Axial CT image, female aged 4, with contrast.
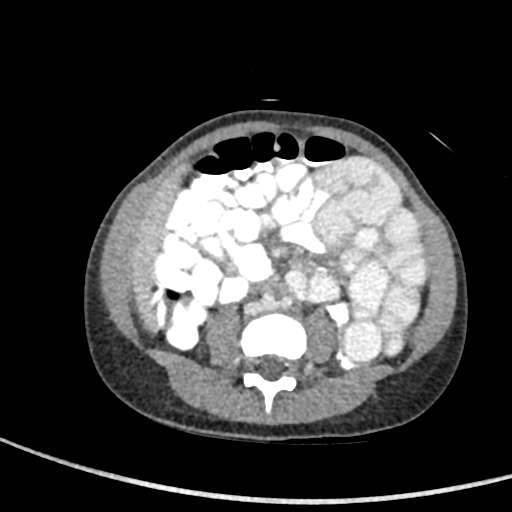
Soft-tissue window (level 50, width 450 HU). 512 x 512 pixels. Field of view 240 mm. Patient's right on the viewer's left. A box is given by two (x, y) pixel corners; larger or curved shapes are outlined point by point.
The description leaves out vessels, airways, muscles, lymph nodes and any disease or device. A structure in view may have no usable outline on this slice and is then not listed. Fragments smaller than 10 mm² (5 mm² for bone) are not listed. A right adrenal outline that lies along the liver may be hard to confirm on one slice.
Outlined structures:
[{"structure": "liver", "location": ["outline (184, 163) (185, 169) (157, 239) (151, 277) (156, 333) (151, 336) (142, 326) (134, 305) (129, 278) (130, 243) (138, 218) (152, 194) (175, 168)"]},
{"structure": "large intestine", "location": ["outline (156, 283) (171, 289) (188, 289) (197, 301) (211, 308) (211, 318) (199, 328) (198, 340) (192, 347) (186, 350) (175, 348) (159, 327) (153, 297) (153, 286)", "outline (253, 131) (324, 134) (341, 140) (346, 152) (342, 158) (323, 164) (282, 162) (274, 171) (257, 173) (233, 189) (238, 202) (235, 207) (229, 207) (217, 199) (200, 201) (191, 186) (192, 166) (197, 158) (223, 138)", "outline (291, 256) (300, 256) (319, 263) (332, 266) (340, 274) (344, 283) (340, 284) (329, 273) (321, 271) (309, 273) (299, 269) (291, 268) (287, 263) (287, 259)", "outline (339, 300) (345, 301) (350, 313) (349, 321) (343, 329) (342, 333) (342, 346) (344, 353) (353, 362) (361, 363) (369, 361) (372, 362) (370, 365) (353, 369) (345, 369) (339, 364) (337, 360) (337, 325) (330, 314) (322, 306) (324, 304) (335, 303)"]},
{"structure": "small intestine", "location": ["outline (354, 156) (369, 158) (390, 174) (401, 190) (403, 203) (417, 218) (422, 233) (426, 283) (420, 293) (421, 308) (404, 348) (396, 356) (361, 361) (349, 357) (344, 336) (352, 320) (352, 311) (346, 277) (332, 257) (316, 255) (297, 243) (283, 242) (276, 228) (266, 229) (258, 235) (277, 271) (262, 283) (254, 295) (232, 303) (205, 303) (190, 287) (171, 287) (157, 278) (155, 259) (160, 237) (180, 189) (187, 189) (199, 203) (217, 201) (234, 209) (240, 205) (235, 190) (260, 174) (273, 173) (285, 164) (301, 164) (314, 169)"]},
{"structure": "bones", "location": ["(240, 313)-(306, 359)", "outline (247, 373) (256, 373) (267, 381) (276, 381) (283, 376) (292, 377) (295, 380) (296, 384) (291, 390) (281, 389) (278, 391) (272, 398) (271, 408) (269, 412) (267, 412) (265, 407) (265, 398) (262, 391) (255, 385) (246, 386) (244, 384) (244, 375)"]},
{"structure": "skin surface", "location": ["outline (256, 108) (334, 116) (375, 132) (408, 164) (454, 232) (463, 259) (467, 287) (463, 349) (457, 367) (439, 397) (425, 411) (402, 425) (354, 437) (281, 443) (201, 436) (142, 416) (110, 390) (94, 365) (84, 324) (84, 277) (94, 237) (109, 207) (139, 172) (182, 135) (218, 116)"]}]